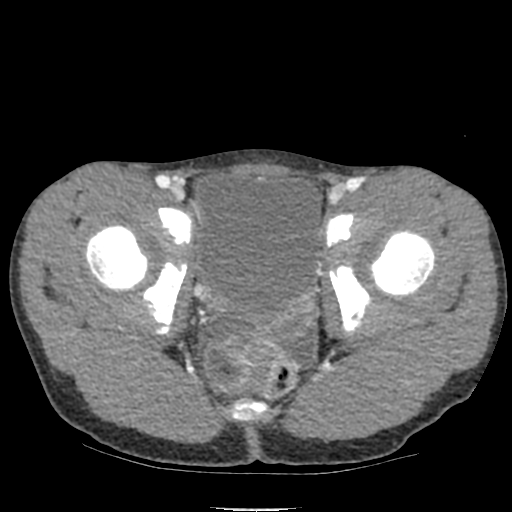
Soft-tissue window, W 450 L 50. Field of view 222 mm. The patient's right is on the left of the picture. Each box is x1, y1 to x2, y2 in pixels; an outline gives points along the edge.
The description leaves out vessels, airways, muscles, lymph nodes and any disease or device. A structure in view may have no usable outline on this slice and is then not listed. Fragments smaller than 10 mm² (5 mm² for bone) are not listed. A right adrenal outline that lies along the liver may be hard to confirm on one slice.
Transverse CT slice, male, 5 years old, with intravenous contrast.
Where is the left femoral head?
Outline [398, 231, 414, 232, 427, 237, 433, 245, 436, 257, 433, 271, 426, 284, 417, 292, 404, 297, 390, 295, 380, 290, 374, 283, 370, 270, 372, 262, 380, 254, 386, 240].
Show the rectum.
Outline [244, 331, 273, 336, 282, 341, 293, 355, 300, 376, 293, 389, 283, 398, 271, 402, 250, 393, 220, 397, 209, 388, 202, 367, 205, 344, 214, 338].
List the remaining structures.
Right femoral head: outline [112, 225, 122, 225, 130, 230, 139, 250, 147, 258, 145, 277, 136, 286, 126, 290, 112, 290, 103, 286, 93, 275, 86, 259, 86, 244, 89, 238, 98, 230]
Urinary bladder: outline [214, 172, 232, 172, 262, 182, 306, 179, 317, 185, 322, 217, 315, 277, 305, 294, 293, 304, 268, 314, 250, 314, 221, 303, 204, 287, 197, 269, 197, 244, 203, 222, 193, 180]
Large intestine: outline [308, 294, 311, 296, 315, 317, 317, 360, 313, 366, 301, 369, 287, 343, 276, 335, 261, 331, 257, 327, 256, 322, 261, 318, 293, 306]
Other bones: outline [167, 262, 170, 262, 178, 269, 182, 264, 185, 264, 186, 270, 176, 296, 176, 302, 172, 311, 172, 319, 168, 325, 168, 330, 165, 333, 159, 333, 157, 330, 165, 324, 158, 322, 154, 318, 151, 313, 151, 310, 153, 309, 148, 307, 148, 304, 151, 302, 144, 299, 143, 294, 149, 287, 155, 284]; x1=158 y1=208 x2=191 y2=244; x1=233 y1=412 x2=250 y2=419; x1=235 y1=402 x2=266 y2=413; x1=326 y1=214 x2=353 y2=246; outline [340, 266, 351, 268, 354, 277, 369, 296, 369, 302, 364, 308, 363, 315, 359, 319, 359, 324, 349, 331, 343, 326, 340, 305, 329, 275, 330, 271, 334, 273]
Skin surface: outline [244, 149, 280, 150, 352, 166, 423, 168, 473, 196, 493, 224, 510, 275, 510, 300, 485, 367, 471, 391, 460, 402, 388, 455, 329, 466, 196, 467, 149, 461, 107, 447, 75, 428, 56, 411, 44, 391, 18, 328, 9, 289, 12, 245, 19, 224, 34, 199, 65, 174, 93, 162, 167, 162]